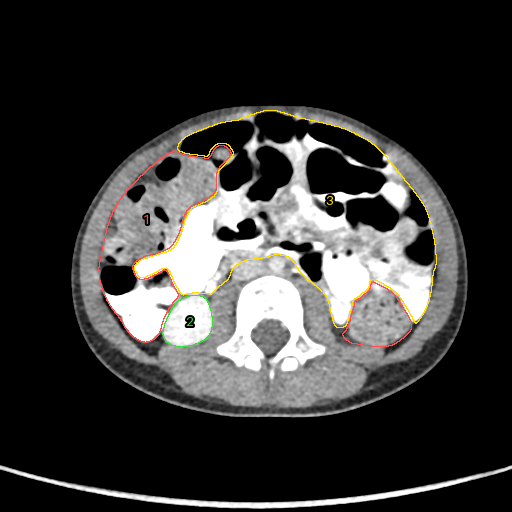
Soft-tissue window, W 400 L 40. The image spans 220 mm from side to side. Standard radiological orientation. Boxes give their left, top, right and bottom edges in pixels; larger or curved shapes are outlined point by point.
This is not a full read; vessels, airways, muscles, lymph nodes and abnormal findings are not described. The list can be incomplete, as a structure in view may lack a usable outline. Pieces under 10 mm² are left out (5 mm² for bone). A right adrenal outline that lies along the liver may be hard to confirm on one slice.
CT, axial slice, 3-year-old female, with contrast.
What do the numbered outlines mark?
1: large intestine
2: right kidney
3: small intestine
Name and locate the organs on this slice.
Large intestine: outline (218, 145) (226, 146) (231, 154) (217, 170) (214, 193) (186, 211) (179, 233) (169, 248) (146, 255) (132, 266) (140, 279) (166, 270) (178, 293) (163, 319) (159, 334) (150, 341) (140, 341) (124, 327) (100, 285) (98, 267) (110, 216) (126, 190) (166, 154) (175, 150) (207, 158); outline (373, 281) (387, 288) (397, 297) (411, 321) (410, 331) (392, 345) (371, 346) (351, 343) (342, 335) (350, 320) (354, 301) (369, 289). Small intestine: outline (263, 110) (277, 110) (339, 126) (367, 139) (387, 157) (419, 197) (431, 223) (436, 264) (429, 301) (416, 323) (399, 296) (372, 279) (368, 288) (353, 300) (346, 325) (336, 327) (323, 292) (298, 270) (290, 258) (279, 254) (240, 262) (228, 279) (211, 294) (181, 294) (166, 268) (145, 277) (137, 275) (134, 270) (136, 262) (174, 246) (189, 210) (214, 195) (218, 170) (233, 153) (225, 143) (216, 144) (207, 156) (184, 153) (177, 149) (181, 139) (208, 126). Right kidney: outline (189, 295) (200, 295) (206, 298) (212, 316) (211, 331) (204, 340) (193, 345) (171, 345) (165, 341) (162, 334) (164, 323) (174, 304) (181, 298). Bones: outline (270, 276) (286, 280) (296, 289) (305, 333) (322, 348) (319, 354) (293, 369) (285, 369) (276, 359) (290, 335) (284, 324) (274, 318) (260, 320) (251, 331) (251, 339) (261, 352) (258, 367) (252, 369) (240, 365) (219, 350) (236, 329) (236, 310) (243, 288) (255, 280). The skin surface is at outline (239, 106) (313, 108) (352, 120) (410, 152) (443, 191) (463, 238) (467, 295) (459, 328) (449, 348) (416, 381) (381, 399) (331, 415) (230, 417) (181, 407) (133, 387) (115, 375) (88, 345) (78, 324) (72, 299) (72, 254) (78, 230) (96, 193) (120, 163) (149, 140) (200, 116).